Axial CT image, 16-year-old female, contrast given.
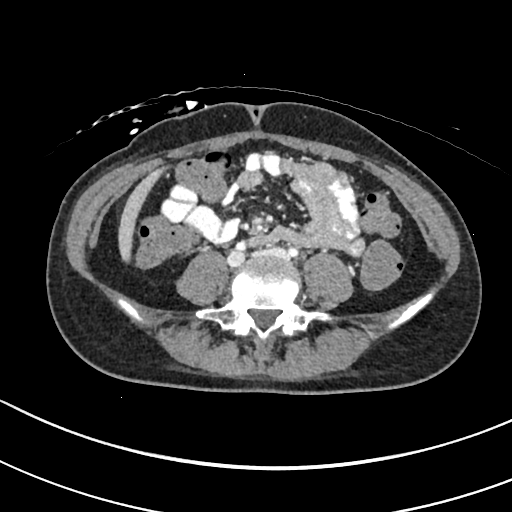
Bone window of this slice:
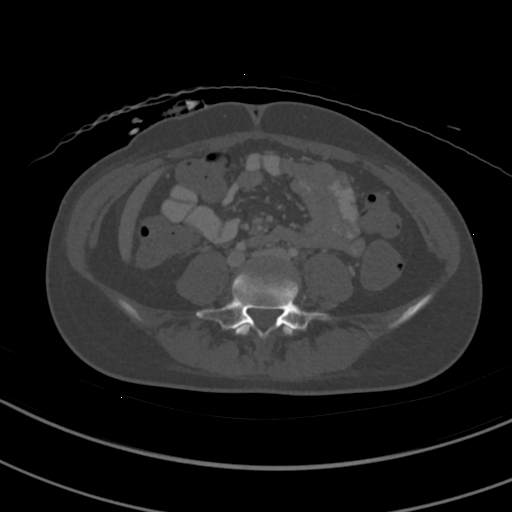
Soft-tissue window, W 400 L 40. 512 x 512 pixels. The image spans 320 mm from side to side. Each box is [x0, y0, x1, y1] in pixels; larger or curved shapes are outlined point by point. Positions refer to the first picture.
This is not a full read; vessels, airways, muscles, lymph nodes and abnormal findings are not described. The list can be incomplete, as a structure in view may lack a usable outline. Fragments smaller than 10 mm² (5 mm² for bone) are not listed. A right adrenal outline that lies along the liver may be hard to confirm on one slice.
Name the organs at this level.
Liver, large intestine and small intestine.
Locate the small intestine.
Outline 175,183 194,192 198,198 197,203 210,207 222,222 234,217 240,218 237,231 231,241 225,245 216,247 192,226 184,223 171,223 161,213 159,209 160,203 169,194 170,188; outline 267,150 274,150 294,161 325,161 346,173 357,199 357,224 365,242 359,257 331,248 295,247 282,240 253,249 247,247 247,239 251,236 266,235 278,224 298,230 310,218 307,207 289,186 292,176 283,173 272,176 264,168 260,169 264,178 260,185 245,193 239,189 231,202 221,204 235,178 244,170 245,157 252,152.
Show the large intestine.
At [135, 215, 199, 269]; [175, 148, 233, 204]; [359, 189, 402, 237]; [359, 239, 404, 291].
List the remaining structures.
- Liver: outline 163,167 165,167 166,169 158,176 150,188 138,212 131,236 131,249 129,257 126,261 120,252 118,237 119,225 123,209 128,198 138,184 146,176
- Bones: [121, 301, 137, 316]; outline 243,273 264,280 286,278 293,281 297,285 294,303 305,312 320,312 326,317 322,320 309,321 303,329 296,329 289,334 280,326 271,329 264,337 261,337 258,331 265,332 274,325 281,313 279,309 251,307 247,312 253,320 254,327 245,334 237,333 231,328 224,328 217,320 207,315 201,317 197,315 203,310 219,310 229,303 233,298 232,288; outline 428,295 430,297 429,299 412,315 403,321 394,324 409,307
- Skin surface: outline 288,100 317,104 352,118 414,164 453,203 471,237 481,276 479,317 461,354 440,373 414,385 328,395 227,393 147,385 118,379 87,363 58,330 46,291 50,235 60,205 72,185 97,162 124,147 136,133 159,120 225,102 267,104